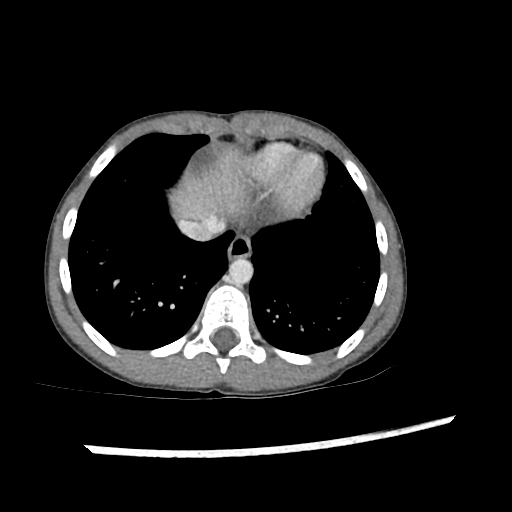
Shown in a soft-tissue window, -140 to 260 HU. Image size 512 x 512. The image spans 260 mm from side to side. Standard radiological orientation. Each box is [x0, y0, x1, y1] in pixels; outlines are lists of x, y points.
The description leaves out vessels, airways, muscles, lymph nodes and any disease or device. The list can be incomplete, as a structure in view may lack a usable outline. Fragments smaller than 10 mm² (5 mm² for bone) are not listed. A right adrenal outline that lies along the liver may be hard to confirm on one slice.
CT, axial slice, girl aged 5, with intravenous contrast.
Structures:
[{"structure": "spinal canal", "location": ["[210, 326, 238, 351]"]},
{"structure": "right lung", "location": ["outline 148,134 201,134 207,138 171,181 158,187 167,215 181,235 195,242 209,242 230,232 232,237 225,250 227,268 207,290 199,312 187,330 164,345 135,349 113,343 86,318 72,288 68,254 78,211 90,187 127,146"]},
{"structure": "left lung", "location": ["outline 328,153 343,165 367,205 375,230 379,275 369,310 347,338 328,349 296,353 270,343 254,319 250,299 250,282 254,275 252,240 263,230 294,224 312,214 328,176"]},
{"structure": "heart", "location": ["outline 272,141 284,142 297,149 319,155 323,163 323,180 317,197 307,207 295,215 267,223 264,220 262,194 252,173 249,155"]},
{"structure": "esophagus", "location": ["[227, 234, 251, 261]"]},
{"structure": "liver", "location": ["outline 210,143 234,144 247,156 263,209 263,223 260,226 229,226 222,216 215,213 200,220 174,217 169,193 181,180 193,156"]},
{"structure": "bones", "location": ["[59, 259, 70, 292]", "[62, 209, 76, 238]", "outline 84,322 90,325 109,343 115,352 114,355 105,352 89,337 84,329", "[90, 146, 114, 176]", "[151, 337, 185, 357]", "outline 222,287 233,288 243,296 248,309 249,335 252,342 264,350 265,358 263,361 257,363 245,355 231,356 229,352 240,342 240,337 234,328 225,324 215,328 208,336 217,350 216,354 201,351 191,358 184,355 184,348 187,343 195,339 203,327 202,318 210,298 216,288", "[216, 358, 229, 373]", "[275, 350, 310, 364]", "[338, 330, 363, 357]", "[346, 161, 366, 190]", "[375, 273, 387, 305]", "[376, 222, 387, 253]"]},
{"structure": "skin surface", "location": ["outline 183,110 270,110 316,122 343,143 387,202 399,229 405,255 403,312 394,332 380,349 332,382 310,391 261,398 140,388 124,383 88,362 63,339 54,325 45,295 44,265 50,226 61,199 86,164 119,130 148,116"]}]